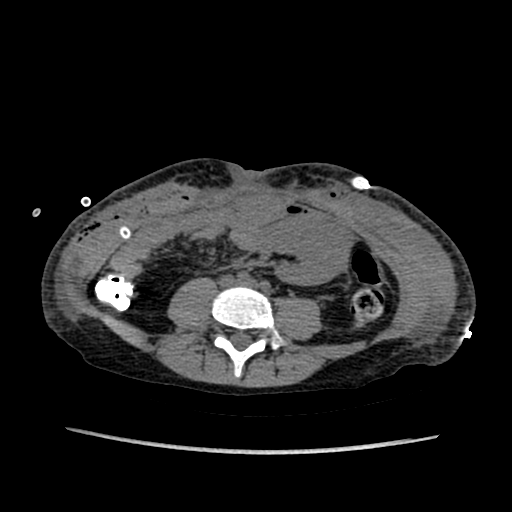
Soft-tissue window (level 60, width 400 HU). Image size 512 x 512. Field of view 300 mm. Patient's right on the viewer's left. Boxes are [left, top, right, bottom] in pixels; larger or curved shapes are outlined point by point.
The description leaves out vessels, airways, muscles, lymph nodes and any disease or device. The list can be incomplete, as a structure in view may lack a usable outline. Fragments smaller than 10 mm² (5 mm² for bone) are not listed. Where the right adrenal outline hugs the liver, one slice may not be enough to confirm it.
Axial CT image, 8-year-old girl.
On this slice:
[{"structure": "large intestine", "location": ["[94, 272, 135, 312]", "[349, 247, 385, 327]"]},
{"structure": "small intestine", "location": ["outline 254,190 286,194 346,223 354,233 354,241 345,270 320,285 299,286 283,281 266,268 234,268 230,263 238,250 224,232 213,240 178,233 155,248 134,276 110,267 110,256 147,221 212,208 236,194"]},
{"structure": "bones", "location": ["[212, 288, 273, 328]", "outline 219,336 227,340 238,351 243,351 253,343 262,339 265,341 265,345 261,351 255,352 243,362 240,374 237,376 235,374 234,361 230,355 223,348 218,347 214,343 216,338"]},
{"structure": "skin surface", "location": ["outline 192,158 215,158 257,170 302,162 326,162 348,168 408,200 453,241 469,269 475,291 475,312 462,344 441,363 411,365 360,387 264,395 220,395 171,384 149,383 91,365 50,328 44,316 40,286 46,261 68,225 105,196 159,168"]}]